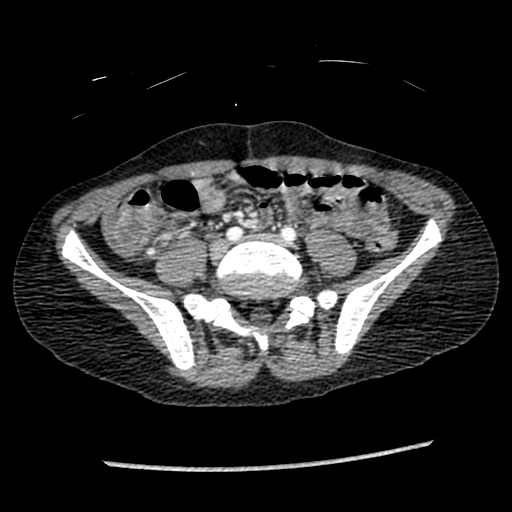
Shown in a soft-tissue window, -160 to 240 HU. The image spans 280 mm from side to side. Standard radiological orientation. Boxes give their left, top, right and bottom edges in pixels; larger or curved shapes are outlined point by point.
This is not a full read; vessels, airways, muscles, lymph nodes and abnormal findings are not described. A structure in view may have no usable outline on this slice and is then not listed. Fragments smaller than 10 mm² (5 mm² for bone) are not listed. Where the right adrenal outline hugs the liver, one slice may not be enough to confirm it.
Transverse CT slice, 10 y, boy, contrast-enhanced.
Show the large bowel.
Outline (141, 186) (148, 190) (152, 204) (163, 209) (164, 216) (145, 249) (135, 257) (123, 258) (110, 247) (102, 235) (101, 218) (107, 206) (114, 199) (132, 188); left=364, top=232, right=397, bottom=252.
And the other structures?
Small bowel: outline (251, 163) (317, 175) (359, 176) (383, 190) (390, 227) (373, 231) (360, 240) (350, 239) (332, 227) (317, 223) (313, 228) (304, 224) (293, 227) (282, 198) (275, 194) (273, 221) (268, 228) (260, 230) (258, 193) (250, 188) (237, 187) (220, 211) (184, 221) (176, 236) (152, 261) (144, 260) (142, 254) (158, 234) (164, 220) (164, 211) (155, 197) (159, 180) (200, 178)
Bone: outline (70, 231) (74, 232) (88, 255) (107, 276) (126, 288) (155, 298) (165, 299) (175, 306) (191, 340) (192, 365) (183, 369) (175, 364) (153, 319) (139, 303) (107, 280) (63, 256) (63, 246); outline (191, 294) (199, 295) (209, 302) (219, 298) (225, 300) (230, 306) (228, 311) (231, 317) (240, 328) (246, 331) (246, 335) (239, 334) (231, 329) (220, 325) (217, 326) (214, 324) (214, 321) (212, 319) (210, 321) (206, 321) (204, 318) (197, 319) (190, 313) (184, 303) (185, 297); left=218, top=241, right=301, bottom=278; left=254, top=333, right=267, bottom=349; left=287, top=296, right=314, bottom=328; left=318, top=291, right=337, bottom=308; outline (431, 219) (439, 231) (439, 241) (403, 268) (387, 284) (367, 313) (351, 348) (343, 353) (339, 352) (335, 345) (337, 325) (348, 295) (356, 288) (378, 279) (401, 263) (416, 246)
Body surface (skin): outline (278, 120) (307, 124) (340, 140) (427, 166) (459, 185) (489, 233) (499, 272) (493, 309) (473, 337) (414, 367) (316, 397) (261, 407) (181, 407) (151, 401) (79, 371) (59, 360) (28, 333) (14, 302) (14, 269) (30, 224) (52, 197) (183, 130) (215, 123) (252, 124)